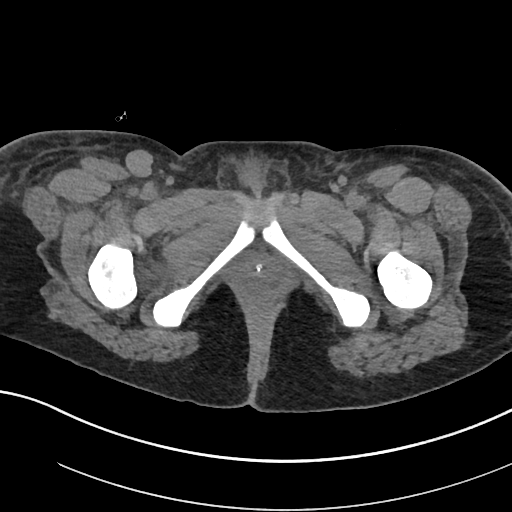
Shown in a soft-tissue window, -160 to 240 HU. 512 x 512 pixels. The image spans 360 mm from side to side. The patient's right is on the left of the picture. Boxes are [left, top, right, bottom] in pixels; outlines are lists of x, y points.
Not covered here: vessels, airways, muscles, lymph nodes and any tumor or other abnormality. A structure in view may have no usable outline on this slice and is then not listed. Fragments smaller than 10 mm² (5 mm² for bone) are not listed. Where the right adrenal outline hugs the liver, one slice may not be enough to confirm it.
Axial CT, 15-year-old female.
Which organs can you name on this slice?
Right proximal femur and left proximal femur.
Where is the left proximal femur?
Outline 392,250 422,267 431,277 431,291 427,301 422,306 411,309 400,308 393,305 386,298 378,280 376,270 382,258.
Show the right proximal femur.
Outline 107,243 127,248 132,253 137,294 130,303 121,309 110,309 101,304 88,282 88,268 100,247.
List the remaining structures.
Other bones: outline 242,222 253,230 253,238 251,241 205,281 187,304 178,325 168,326 159,324 153,315 156,302 176,290 187,287 201,275 231,242; outline 274,220 292,247 331,286 362,295 367,300 369,312 361,325 346,325 331,295 304,269 265,239 263,231
Skin surface: outline 46,130 118,130 145,136 178,152 220,140 301,140 335,150 413,144 458,154 479,165 511,190 511,352 458,381 402,401 366,409 270,413 251,407 207,407 163,397 105,377 23,341 5,337 0,334 0,147 17,138